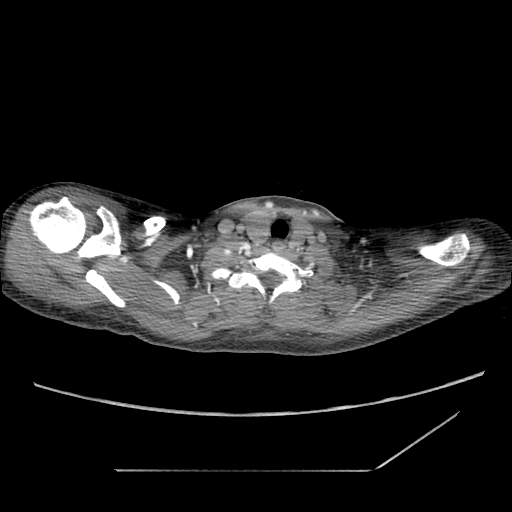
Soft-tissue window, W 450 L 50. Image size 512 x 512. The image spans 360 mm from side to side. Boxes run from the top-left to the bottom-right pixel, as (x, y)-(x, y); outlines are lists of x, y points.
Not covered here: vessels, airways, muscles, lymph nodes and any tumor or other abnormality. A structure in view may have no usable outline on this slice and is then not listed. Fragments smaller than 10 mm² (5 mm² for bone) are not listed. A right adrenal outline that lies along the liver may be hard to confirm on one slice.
Transverse CT slice, female, 15 years old, contrast-enhanced.
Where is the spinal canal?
At (263, 271)-(278, 285).
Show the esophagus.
At (271, 241)-(285, 250).
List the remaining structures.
Bones: (30, 197)-(85, 253); outline (100, 208) (103, 208) (111, 213) (117, 222) (120, 240) (119, 253) (115, 256) (101, 254) (92, 257) (81, 257) (78, 254) (78, 251) (84, 242) (91, 236) (98, 234) (103, 229) (104, 224) (98, 214) (98, 210); outline (90, 270) (94, 270) (105, 280) (110, 288) (121, 298) (123, 301) (123, 305) (119, 306) (113, 303) (102, 292) (86, 280) (86, 274); (144, 216)-(164, 234); (159, 282)-(179, 302); outline (219, 268) (226, 269) (231, 275) (240, 274) (243, 272) (249, 272) (253, 274) (261, 284) (263, 291) (260, 291) (257, 288) (247, 284) (244, 284) (240, 287) (233, 287) (230, 284) (229, 279) (227, 277) (215, 277) (213, 275) (213, 273); outline (267, 253) (272, 253) (284, 258) (296, 266) (294, 270) (295, 277) (301, 283) (296, 290) (285, 291) (273, 298) (272, 297) (274, 290) (284, 281) (286, 276) (272, 268) (262, 270) (256, 267) (253, 260); (298, 269)-(311, 275); (421, 235)-(469, 267)
Skin surface: outline (55, 182) (95, 186) (187, 214) (209, 212) (244, 198) (291, 196) (318, 204) (342, 220) (360, 226) (483, 218) (510, 235) (510, 283) (491, 300) (384, 341) (337, 353) (288, 355) (191, 351) (157, 345) (131, 335) (80, 327) (40, 315) (16, 303) (1, 289) (2, 216) (26, 192)